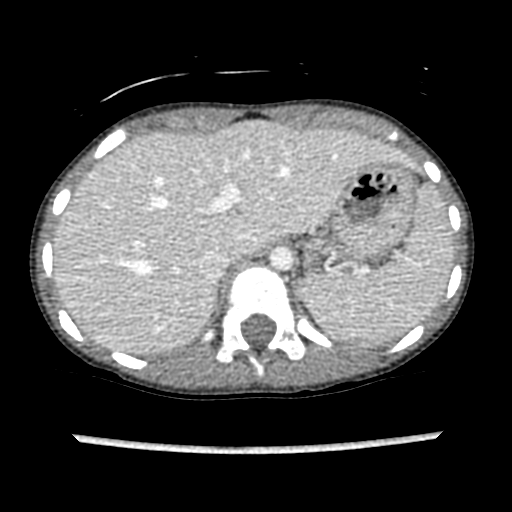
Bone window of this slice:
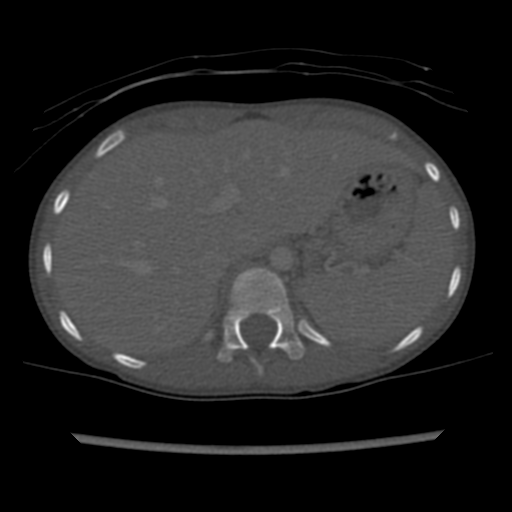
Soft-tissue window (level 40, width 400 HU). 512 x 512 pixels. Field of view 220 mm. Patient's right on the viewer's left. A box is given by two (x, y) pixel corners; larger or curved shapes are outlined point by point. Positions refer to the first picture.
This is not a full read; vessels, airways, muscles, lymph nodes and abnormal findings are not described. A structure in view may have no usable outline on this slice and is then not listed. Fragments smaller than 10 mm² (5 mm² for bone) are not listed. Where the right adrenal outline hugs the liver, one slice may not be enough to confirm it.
Pediatric CT, axial slice, 4 y, female, with intravenous and oral contrast.
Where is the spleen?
Outline (423, 181) (435, 185) (451, 232) (451, 264) (436, 305) (413, 328) (391, 341) (361, 345) (337, 339) (307, 310) (302, 293) (305, 279) (313, 274) (368, 278) (395, 259) (406, 247) (415, 227) (417, 192).
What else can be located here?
Liver: outline (249, 120) (271, 120) (294, 129) (315, 126) (351, 128) (411, 155) (415, 159) (415, 167) (412, 169) (386, 160) (372, 161) (356, 170) (344, 183) (320, 226) (269, 239) (239, 255) (217, 284) (215, 306) (207, 323) (192, 339) (149, 354) (123, 352) (97, 342) (68, 313) (58, 292) (54, 270) (54, 242) (58, 226) (86, 176) (109, 153) (143, 134) (207, 135)
Spinal canal: outline (255, 314) (263, 314) (268, 316) (272, 319) (277, 327) (276, 332) (269, 343) (261, 348) (249, 345) (243, 339) (241, 334) (242, 323) (247, 318)
Stomach: outline (380, 162) (399, 166) (409, 174) (413, 183) (413, 212) (404, 239) (397, 247) (377, 257) (322, 255) (321, 244) (344, 187) (356, 173)
Skeleton: (42, 243)-(52, 275); (53, 189)-(70, 214); (59, 310)-(82, 341); (95, 129)-(125, 157); (112, 351)-(146, 368); outline (254, 267) (268, 269) (283, 283) (287, 303) (293, 316) (293, 330) (304, 347) (304, 352) (298, 359) (290, 358) (281, 348) (271, 349) (268, 346) (276, 333) (276, 322) (265, 313) (259, 312) (251, 313) (240, 322) (240, 332) (248, 348) (235, 349) (231, 353) (230, 361) (221, 361) (217, 358) (224, 345) (224, 318) (233, 305) (230, 300) (233, 282) (238, 274); (297, 318)-(331, 347); (388, 131)-(397, 139); (391, 326)-(423, 351); (424, 162)-(440, 182); (447, 266)-(461, 297); (448, 206)-(460, 230)
Outer skin contour: outline (308, 98) (356, 102) (392, 116) (421, 138) (455, 178) (471, 215) (474, 251) (467, 291) (446, 329) (422, 352) (392, 371) (326, 389) (288, 394) (171, 394) (124, 380) (73, 354) (42, 315) (29, 269) (36, 215) (50, 186) (68, 163) (110, 125) (150, 106) (181, 101) (264, 103)